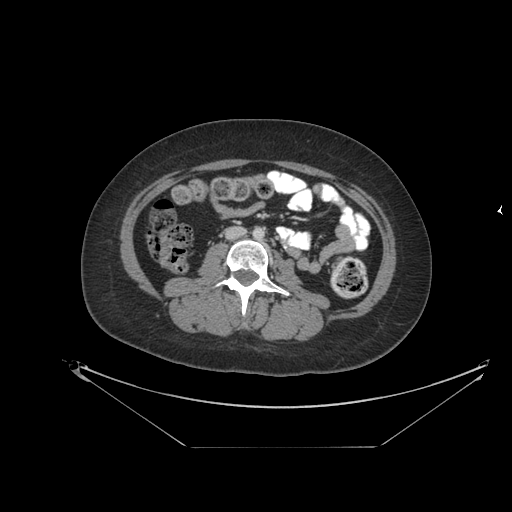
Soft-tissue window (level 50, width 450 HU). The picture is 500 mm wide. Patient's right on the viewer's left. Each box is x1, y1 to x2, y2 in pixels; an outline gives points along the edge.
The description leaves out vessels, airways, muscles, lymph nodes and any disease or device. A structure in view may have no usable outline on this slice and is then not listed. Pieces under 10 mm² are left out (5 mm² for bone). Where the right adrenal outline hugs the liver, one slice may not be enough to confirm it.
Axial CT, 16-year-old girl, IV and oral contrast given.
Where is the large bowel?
Outline [218, 176, 243, 179, 252, 188, 259, 180, 268, 179, 274, 189, 266, 198, 252, 189, 244, 200, 220, 199, 208, 193, 201, 202, 193, 200, 176, 204, 176, 222, 192, 226, 194, 241, 192, 253, 186, 258, 187, 271, 184, 274, 172, 273, 156, 262, 148, 251, 145, 225, 149, 207, 153, 201, 178, 184, 187, 185, 190, 180, 199, 178, 209, 185]; x1=330 y1=256 x2=367 y2=298.
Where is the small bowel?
Outline [210, 196, 214, 197, 225, 206, 239, 209, 245, 209, 260, 201, 263, 201, 265, 205, 264, 207, 258, 209, 252, 214, 244, 217, 221, 219, 218, 217, 212, 205]; outline [272, 170, 291, 174, 303, 180, 309, 188, 317, 182, 333, 186, 353, 212, 362, 214, 368, 221, 371, 230, 367, 236, 366, 248, 330, 256, 317, 273, 301, 270, 296, 264, 296, 258, 280, 243, 276, 227, 283, 226, 294, 231, 309, 232, 310, 249, 301, 253, 311, 263, 317, 262, 321, 249, 338, 239, 335, 228, 342, 213, 336, 204, 323, 201, 314, 192, 311, 193, 311, 206, 308, 211, 288, 208, 287, 203, 294, 194, 276, 191, 275, 185, 266, 175].
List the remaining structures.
Bone: outline [244, 240, 258, 242, 263, 246, 268, 257, 266, 268, 268, 279, 288, 294, 286, 295, 278, 291, 269, 292, 255, 289, 247, 299, 248, 302, 245, 313, 242, 313, 239, 293, 221, 282, 233, 277, 242, 285, 248, 286, 259, 277, 259, 275, 249, 267, 246, 269, 239, 268, 233, 271, 226, 263, 228, 253, 232, 246]
Body surface (skin): outline [233, 118, 296, 120, 340, 132, 383, 159, 407, 190, 429, 239, 431, 284, 419, 319, 403, 340, 385, 355, 361, 367, 336, 373, 274, 377, 209, 371, 173, 363, 127, 345, 103, 331, 91, 317, 82, 292, 80, 258, 86, 225, 100, 194, 124, 165, 154, 142, 190, 126]